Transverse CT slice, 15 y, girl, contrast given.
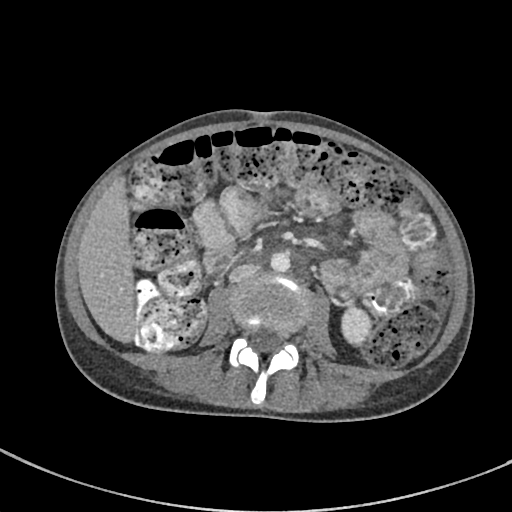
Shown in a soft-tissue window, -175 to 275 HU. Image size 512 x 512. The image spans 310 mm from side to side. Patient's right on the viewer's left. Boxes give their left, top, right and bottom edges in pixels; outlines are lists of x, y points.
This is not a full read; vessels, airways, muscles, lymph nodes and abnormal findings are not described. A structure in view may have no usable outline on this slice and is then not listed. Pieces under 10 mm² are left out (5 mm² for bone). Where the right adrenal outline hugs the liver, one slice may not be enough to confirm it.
Outlined structures:
Liver at outline (120, 178) (124, 180) (126, 194) (134, 322) (133, 337) (127, 342) (107, 334) (95, 320) (84, 298) (78, 267) (80, 241) (88, 217) (104, 191). Small intestine at outline (225, 185) (262, 195) (281, 186) (291, 191) (313, 188) (331, 195) (341, 208) (328, 217) (313, 217) (288, 203) (282, 206) (270, 218) (256, 225) (211, 277) (204, 268) (202, 237) (191, 214) (196, 206); outline (367, 206) (394, 216) (408, 207) (415, 207) (430, 216) (439, 240) (433, 266) (417, 274) (420, 297) (401, 311) (380, 319) (357, 301) (329, 292) (318, 274) (318, 264) (322, 259) (353, 261) (367, 245) (353, 220) (353, 211). Large intestine: outline (252, 125) (314, 132) (375, 158) (395, 168) (413, 183) (419, 192) (420, 204) (408, 205) (398, 214) (373, 204) (347, 208) (331, 193) (315, 187) (290, 189) (280, 182) (271, 191) (252, 192) (220, 177) (219, 185) (211, 187) (201, 201) (183, 208) (201, 263) (201, 293) (209, 313) (205, 330) (192, 346) (180, 351) (158, 354) (140, 349) (134, 341) (134, 285) (139, 278) (152, 273) (133, 266) (130, 229) (136, 214) (128, 206) (126, 170) (136, 159) (155, 154) (175, 142); outline (442, 245) (449, 253) (453, 283) (451, 299) (437, 336) (428, 348) (402, 368) (382, 370) (374, 367) (362, 355) (364, 345) (386, 318) (402, 312) (422, 298) (419, 275) (436, 265). The left kidney is at left=341, top=307, right=372, bottom=343. Skeleton: left=230, top=339, right=258, bottom=371; left=248, top=318, right=259, bottom=324; outline (287, 345) (292, 345) (296, 349) (298, 355) (297, 363) (290, 369) (279, 369) (268, 374) (265, 382) (265, 396) (259, 403) (254, 403) (252, 401) (251, 394) (261, 373) (265, 373) (268, 370) (274, 355) (283, 350); left=276, top=277, right=298, bottom=290. Outer skin contour: outline (230, 109) (300, 111) (339, 122) (406, 161) (448, 205) (461, 229) (471, 259) (475, 290) (473, 318) (458, 366) (427, 399) (393, 415) (330, 423) (180, 413) (142, 407) (118, 399) (96, 386) (74, 363) (60, 333) (54, 279) (62, 237) (77, 205) (112, 164) (138, 145) (190, 118).